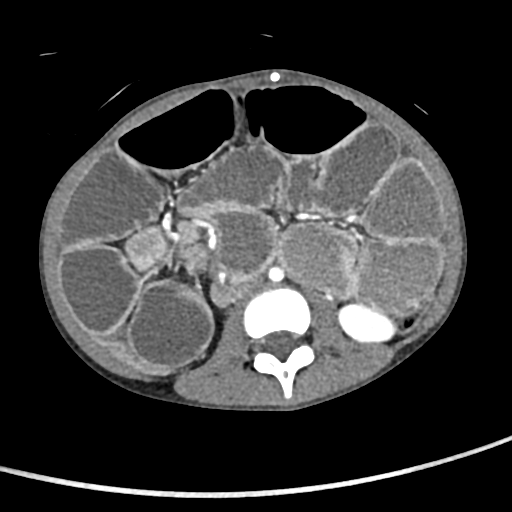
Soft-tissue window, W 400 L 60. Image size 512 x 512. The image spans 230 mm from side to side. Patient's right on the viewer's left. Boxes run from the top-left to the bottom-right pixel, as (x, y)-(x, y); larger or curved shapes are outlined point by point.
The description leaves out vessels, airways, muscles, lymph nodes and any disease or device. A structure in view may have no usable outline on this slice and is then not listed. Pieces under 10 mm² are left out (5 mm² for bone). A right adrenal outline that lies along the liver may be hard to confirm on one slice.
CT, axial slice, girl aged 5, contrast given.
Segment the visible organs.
Duodenum: (229, 277)-(252, 284). Small bowel: outline (289, 83) (320, 84) (347, 96) (394, 128) (401, 137) (403, 150) (417, 158) (431, 174) (446, 217) (442, 232) (443, 267) (435, 286) (413, 305) (400, 311) (384, 312) (370, 308) (356, 298) (341, 299) (318, 287) (301, 283) (275, 260) (256, 273) (230, 277) (227, 281) (231, 299) (219, 307) (210, 298) (211, 276) (208, 273) (190, 273) (180, 254) (173, 249) (142, 271) (139, 280) (144, 284) (172, 277) (201, 292) (213, 318) (213, 333) (201, 354) (181, 365) (152, 365) (141, 360) (120, 336) (84, 329) (70, 312) (58, 281) (58, 222) (68, 195) (92, 159) (124, 130) (204, 88) (245, 90). Large bowel at outline (109, 335) (114, 335) (121, 339) (130, 348) (134, 356) (144, 364) (148, 366) (169, 369) (174, 371) (164, 374) (152, 374) (138, 370) (119, 361) (108, 353) (94, 339) (94, 336); outline (430, 294) (433, 294) (433, 297) (418, 324) (411, 331) (397, 334) (397, 327) (393, 320) (393, 317) (417, 305). Left kidney: outline (347, 305) (362, 306) (388, 318) (395, 326) (394, 334) (390, 338) (383, 341) (361, 341) (350, 336) (345, 332) (338, 318) (340, 310). Bone: outline (280, 288) (296, 292) (305, 300) (310, 318) (306, 330) (298, 334) (281, 329) (271, 331) (258, 338) (252, 337) (246, 331) (244, 324) (244, 312) (247, 306) (258, 295); outline (301, 346) (308, 346) (311, 349) (314, 357) (310, 363) (296, 370) (292, 381) (291, 396) (287, 398) (284, 395) (284, 390) (279, 380) (273, 374) (258, 371) (254, 367) (254, 359) (259, 353) (268, 353) (274, 356) (281, 363) (284, 363) (290, 354). The body surface (skin) is at outline (267, 70) (298, 74) (376, 100) (409, 122) (435, 149) (455, 183) (465, 224) (466, 266) (455, 304) (437, 331) (398, 365) (353, 391) (309, 407) (289, 411) (212, 409) (163, 401) (125, 389) (83, 361) (65, 341) (49, 313) (41, 286) (38, 257) (40, 227) (48, 200) (72, 163) (145, 102) (174, 90) (209, 86) (240, 74).